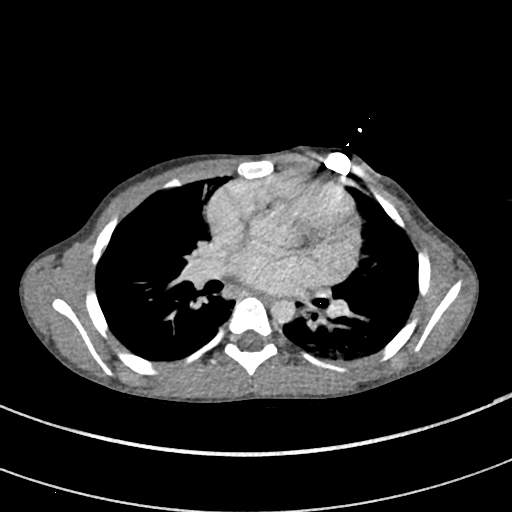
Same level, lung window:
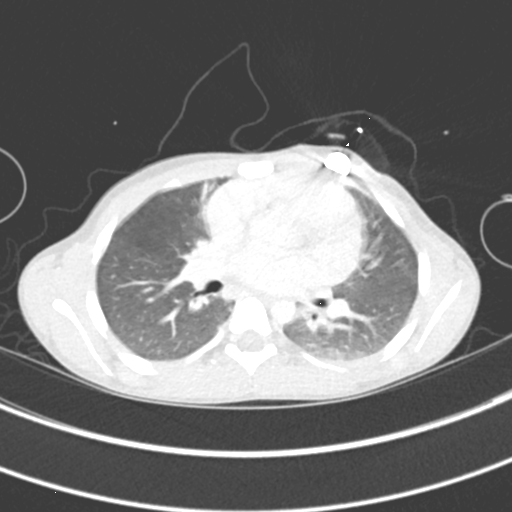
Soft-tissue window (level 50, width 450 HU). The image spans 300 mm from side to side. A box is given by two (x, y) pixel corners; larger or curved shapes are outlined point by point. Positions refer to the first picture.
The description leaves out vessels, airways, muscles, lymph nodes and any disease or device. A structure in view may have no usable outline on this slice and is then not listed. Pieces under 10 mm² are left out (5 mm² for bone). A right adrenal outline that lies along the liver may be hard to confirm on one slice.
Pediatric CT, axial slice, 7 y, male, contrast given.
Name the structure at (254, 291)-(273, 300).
Esophagus.
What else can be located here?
Right lung: outline (194, 182) (202, 183) (200, 215) (208, 237) (198, 239) (182, 256) (185, 264) (165, 288) (168, 290) (186, 281) (198, 291) (211, 280) (216, 280) (222, 286) (213, 295) (231, 302) (232, 306) (229, 316) (217, 327) (215, 334) (194, 351) (178, 359) (148, 359) (128, 348) (108, 325) (96, 292) (96, 269) (112, 234) (130, 213) (157, 192) with a hole (198, 295) (205, 295) (209, 301) (193, 311) (189, 308) (189, 301) with a hole (174, 309) (177, 310) (174, 320) (165, 320); (212, 179)-(223, 187)
Heart: outline (271, 175) (301, 175) (324, 180) (339, 186) (352, 199) (360, 220) (360, 245) (352, 269) (336, 283) (306, 293) (270, 291) (243, 279) (224, 258) (207, 220) (210, 199) (228, 183)
Spinal canal: (239, 331)-(262, 351)
Left lung: outline (352, 189) (371, 198) (382, 208) (404, 232) (417, 255) (417, 295) (413, 305) (399, 330) (372, 353) (346, 353) (333, 348) (324, 351) (314, 343) (300, 345) (284, 332) (284, 327) (296, 320) (302, 320) (313, 333) (319, 328) (330, 333) (335, 328) (350, 328) (337, 323) (335, 320) (338, 318) (366, 319) (355, 313) (345, 299) (333, 295) (333, 288) (343, 283) (368, 257) (363, 250) (366, 220) (350, 192)
Bones: outline (55, 299) (60, 299) (64, 301) (70, 307) (84, 329) (95, 352) (111, 374) (106, 373) (91, 354) (79, 330) (74, 323) (67, 316) (60, 313) (53, 307) (52, 304); outline (92, 292) (95, 295) (97, 303) (105, 320) (105, 336) (102, 335) (93, 324) (86, 306) (87, 296) (89, 293); outline (114, 219) (116, 220) (116, 222) (109, 239) (101, 249) (99, 257) (94, 263) (92, 261) (93, 248) (96, 244) (98, 236) (103, 229); outline (119, 354) (130, 354) (147, 361) (150, 363) (155, 373) (140, 374) (134, 371) (122, 361); (166, 179)-(179, 186); outline (220, 331) (222, 332) (222, 335) (216, 344) (204, 351) (197, 358) (189, 362) (187, 360) (190, 356) (207, 345); outline (228, 344) (233, 344) (241, 352) (258, 352) (261, 351) (266, 345) (273, 344) (276, 349) (276, 352) (260, 363) (252, 374) (249, 374) (241, 364) (226, 353) (225, 348); (230, 297)-(270, 336); (238, 161)-(272, 178); outline (304, 354) (307, 354) (324, 364) (342, 368) (343, 371) (338, 371) (336, 369) (323, 367) (321, 365) (312, 363) (304, 356); outline (375, 193) (393, 206) (400, 217) (403, 225) (400, 225) (387, 213) (376, 197); outline (414, 320) (415, 325) (406, 341) (392, 356) (384, 359) (383, 358) (385, 355) (384, 352) (386, 346) (403, 328); outline (458, 282) (460, 283) (460, 288) (457, 295) (434, 324) (419, 349) (416, 350) (415, 347) (420, 340) (436, 308) (450, 289); (419, 253)-(430, 294)
Skin surface: outline (300, 146) (343, 150) (387, 176) (468, 257) (477, 275) (477, 302) (465, 331) (441, 358) (419, 371) (348, 397) (167, 403) (123, 395) (86, 379) (64, 365) (34, 333) (20, 303) (20, 281) (24, 271) (39, 254) (74, 233) (118, 184) (150, 166) (182, 156) (262, 154)